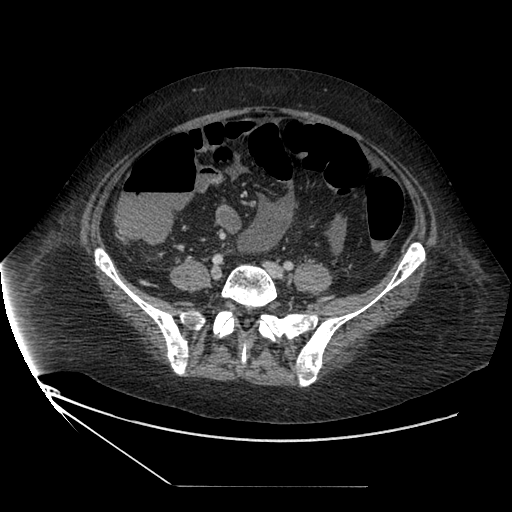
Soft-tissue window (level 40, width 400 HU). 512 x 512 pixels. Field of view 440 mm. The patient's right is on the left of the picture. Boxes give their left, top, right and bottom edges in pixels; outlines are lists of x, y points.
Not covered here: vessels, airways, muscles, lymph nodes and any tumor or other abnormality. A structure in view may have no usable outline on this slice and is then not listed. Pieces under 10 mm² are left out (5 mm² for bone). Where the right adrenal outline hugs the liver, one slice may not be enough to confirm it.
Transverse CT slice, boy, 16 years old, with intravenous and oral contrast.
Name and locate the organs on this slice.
Small intestine: outline (264, 117) (273, 117) (279, 122) (279, 137) (293, 164) (294, 179) (282, 183) (260, 172) (249, 160) (245, 139) (239, 137) (229, 143) (235, 157) (218, 166) (221, 183) (197, 194) (201, 164) (189, 129) (214, 119) (225, 121); left=215, top=203, right=242, bottom=233
Large intestine: outline (179, 131) (188, 134) (196, 156) (197, 170) (189, 201) (174, 212) (169, 232) (161, 243) (148, 244) (142, 239) (120, 241) (114, 230) (113, 215) (126, 171) (153, 144); outline (290, 118) (301, 122) (325, 122) (351, 134) (363, 148) (371, 175) (388, 175) (400, 183) (405, 200) (404, 214) (395, 236) (384, 248) (374, 251) (369, 242) (364, 209) (367, 185) (364, 183) (347, 194) (338, 195) (330, 191) (319, 173) (301, 167) (300, 156) (289, 153) (282, 136) (284, 123)
Skeleton: outline (98, 248) (106, 253) (118, 277) (129, 289) (146, 303) (154, 305) (155, 308) (171, 314) (180, 335) (187, 342) (187, 353) (189, 356) (182, 374) (177, 373) (171, 366) (167, 356) (168, 350) (166, 341) (158, 324) (96, 264) (95, 251); left=180, top=310, right=205, bottom=329; left=213, top=311, right=234, bottom=337; left=221, top=265, right=276, bottom=306; left=241, top=344, right=246, bottom=362; left=259, top=314, right=317, bottom=341; outline (413, 243) (419, 243) (422, 246) (425, 253) (424, 259) (405, 279) (388, 290) (363, 311) (342, 323) (334, 331) (324, 348) (322, 363) (315, 380) (307, 385) (301, 385) (298, 375) (301, 372) (296, 364) (297, 359) (315, 331) (327, 319) (354, 312) (367, 305) (382, 292) (392, 279) (404, 255)
Outer skin contour: outline (236, 66) (297, 68) (340, 78) (383, 101) (425, 141) (510, 282) (499, 333) (489, 359) (481, 369) (438, 391) (384, 411) (334, 423) (298, 426) (205, 419) (123, 395) (78, 373) (33, 374) (16, 342) (1, 298) (1, 258) (28, 233) (88, 150) (122, 113) (172, 82) (193, 74)